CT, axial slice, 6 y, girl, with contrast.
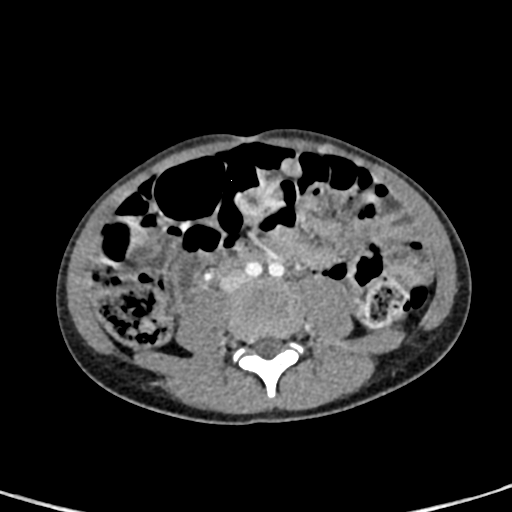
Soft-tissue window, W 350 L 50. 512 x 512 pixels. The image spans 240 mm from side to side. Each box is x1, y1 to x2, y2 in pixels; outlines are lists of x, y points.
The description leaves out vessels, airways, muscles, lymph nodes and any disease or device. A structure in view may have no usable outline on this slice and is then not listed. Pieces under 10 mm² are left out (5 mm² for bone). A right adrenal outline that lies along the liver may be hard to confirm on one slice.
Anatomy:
The small bowel is at outline [253, 139, 341, 154, 370, 169, 407, 205, 423, 227, 434, 259, 433, 283, 415, 282, 406, 289, 391, 274, 382, 273, 367, 285, 356, 304, 346, 285, 338, 279, 316, 273, 296, 278, 281, 263, 255, 260, 224, 272, 214, 288, 199, 294, 178, 315, 168, 278, 161, 269, 147, 266, 134, 271, 128, 269, 132, 226, 125, 218, 108, 214, 147, 176, 188, 158] with a hole [281, 175, 291, 176, 301, 195, 313, 183, 329, 185, 338, 193, 340, 202, 331, 212, 308, 216, 294, 230, 259, 236, 244, 224, 234, 196, 239, 191]. Large bowel at outline [107, 220, 123, 221, 129, 226, 130, 242, 124, 263, 127, 272, 134, 274, 152, 269, 161, 272, 166, 279, 173, 309, 173, 334, 163, 345, 143, 350, 128, 348, 117, 341, 94, 314, 86, 287, 86, 269, 95, 240]; outline [284, 176, 290, 177, 295, 182, 300, 196, 313, 185, 320, 184, 333, 189, 338, 196, 338, 202, 329, 211, 307, 215, 296, 227, 288, 231, 259, 234, 245, 222, 243, 213, 236, 203, 236, 196, 241, 192, 256, 189, 273, 178]; outline [384, 274, 391, 276, 405, 291, 408, 291, 415, 284, 424, 285, 428, 289, 429, 296, 423, 308, 413, 316, 382, 329, 369, 329, 358, 320, 358, 306, 369, 285]. The bone is at x1=234 y1=349 x2=244 y2=360; outline [288, 349, 295, 351, 298, 355, 298, 358, 294, 363, 289, 365, 279, 375, 275, 383, 274, 395, 270, 397, 267, 393, 267, 387, 263, 379, 256, 372, 241, 367, 239, 361, 243, 357, 248, 355, 256, 355, 264, 360, 271, 360, 278, 354]; x1=291 y1=344 x2=302 y2=352. The body surface (skin) is at outline [279, 129, 302, 129, 324, 134, 375, 156, 414, 180, 440, 206, 461, 241, 471, 279, 467, 317, 451, 348, 429, 370, 394, 391, 345, 411, 298, 421, 246, 425, 195, 422, 140, 407, 97, 384, 70, 353, 56, 309, 60, 263, 85, 213, 118, 180, 179, 142, 208, 134, 250, 140].